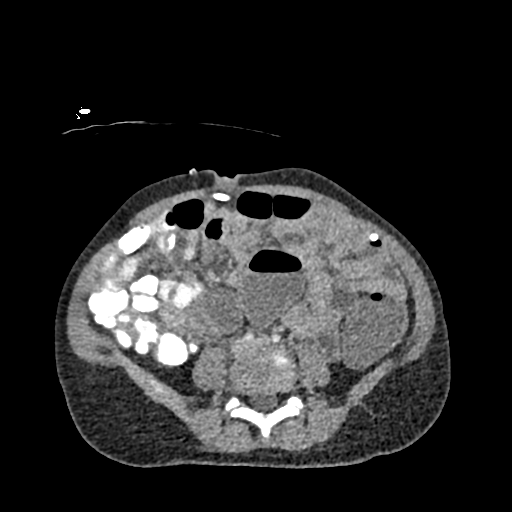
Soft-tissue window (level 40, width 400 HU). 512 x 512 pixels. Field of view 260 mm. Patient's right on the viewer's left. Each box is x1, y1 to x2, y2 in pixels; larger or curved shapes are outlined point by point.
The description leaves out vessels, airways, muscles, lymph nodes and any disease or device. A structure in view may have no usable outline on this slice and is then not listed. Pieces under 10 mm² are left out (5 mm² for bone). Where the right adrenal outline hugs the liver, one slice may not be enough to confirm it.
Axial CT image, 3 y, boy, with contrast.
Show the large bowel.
Outline [131, 310, 138, 310, 156, 319, 170, 331, 193, 343, 197, 350, 181, 365, 166, 367, 125, 349, 115, 341, 104, 327, 112, 324, 113, 316]; outline [371, 291, 404, 299, 408, 310, 408, 325, 401, 340, 389, 352, 370, 365, 354, 370, 344, 363, 338, 340, 338, 325, 348, 310]; area 18.3 cm².
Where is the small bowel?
Outline [234, 190, 277, 190, 299, 194, 372, 228, 384, 238, 404, 278, 407, 297, 373, 289, 356, 300, 337, 323, 341, 361, 336, 364, 330, 362, 321, 347, 302, 339, 277, 320, 265, 328, 258, 328, 250, 325, 244, 317, 241, 326, 232, 333, 200, 345, 140, 309, 120, 311, 110, 317, 109, 324, 94, 321, 88, 300, 106, 255, 122, 234, 182, 200]; area 89.5 cm².
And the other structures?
Bone: outline [292, 397, 296, 397, 302, 404, 302, 406, 299, 409, 299, 412, 295, 415, 289, 415, 277, 421, 270, 427, 267, 436, 264, 436, 262, 434, 261, 428, 255, 423, 242, 417, 232, 416, 230, 414, 234, 409, 233, 408, 228, 410, 226, 409, 226, 405, 229, 401, 232, 398, 235, 398, 239, 402, 239, 404, 236, 406, 237, 408, 245, 407, 266, 417, 284, 406]
Body surface (skin): outline [281, 168, 310, 170, 335, 182, 395, 227, 424, 259, 439, 290, 449, 341, 449, 388, 439, 415, 426, 432, 408, 446, 343, 466, 140, 467, 121, 463, 100, 453, 78, 431, 56, 369, 56, 310, 74, 262, 115, 211, 134, 193, 154, 182, 195, 170, 239, 175]